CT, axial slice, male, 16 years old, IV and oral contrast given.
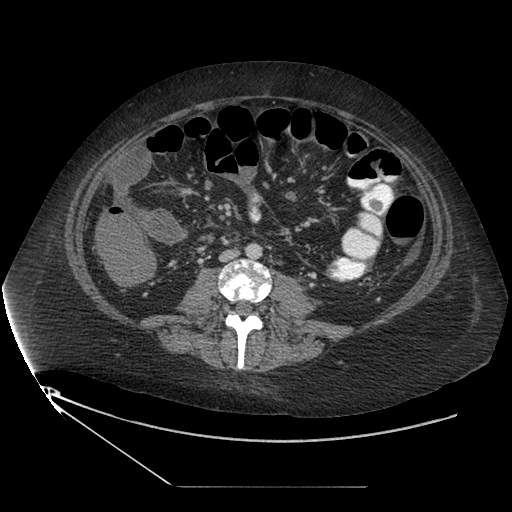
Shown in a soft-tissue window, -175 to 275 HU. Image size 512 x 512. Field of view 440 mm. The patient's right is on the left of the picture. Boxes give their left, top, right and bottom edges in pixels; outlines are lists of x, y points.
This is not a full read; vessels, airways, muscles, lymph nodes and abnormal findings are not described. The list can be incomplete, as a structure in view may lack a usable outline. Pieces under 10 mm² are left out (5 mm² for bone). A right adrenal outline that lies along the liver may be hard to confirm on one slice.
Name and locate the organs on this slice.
Large intestine at outline (109, 204) (120, 206) (137, 223) (144, 241) (153, 251) (156, 269) (147, 280) (141, 283) (130, 286) (116, 284) (97, 256) (94, 246) (96, 227) (102, 209); outline (400, 192) (414, 194) (422, 200) (426, 209) (426, 220) (423, 229) (413, 240) (403, 245) (395, 245) (390, 240) (386, 231) (384, 216) (391, 202). Small intestine at outline (228, 103) (244, 104) (254, 114) (269, 106) (319, 108) (363, 133) (371, 145) (389, 148) (400, 156) (403, 174) (393, 184) (391, 197) (381, 214) (383, 237) (368, 272) (350, 281) (336, 281) (322, 274) (329, 261) (342, 253) (339, 240) (353, 225) (353, 214) (361, 209) (358, 200) (361, 191) (343, 182) (353, 159) (346, 157) (341, 149) (333, 152) (320, 147) (312, 137) (294, 142) (288, 132) (277, 141) (270, 142) (255, 134) (253, 136) (260, 155) (254, 184) (264, 201) (260, 220) (254, 224) (248, 222) (246, 197) (242, 190) (231, 181) (210, 175) (204, 169) (201, 139) (186, 139) (181, 150) (174, 154) (152, 156) (146, 175) (129, 188) (131, 199) (139, 207) (147, 210) (163, 207) (174, 216) (185, 232) (181, 241) (169, 245) (152, 238) (134, 215) (112, 198) (112, 187) (105, 173) (117, 157) (170, 122) (181, 124) (186, 118) (198, 114) (212, 121) (217, 108). The bones are at outline (240, 259) (251, 259) (260, 264) (269, 273) (271, 288) (268, 294) (260, 301) (251, 301) (247, 299) (231, 301) (219, 289) (221, 281) (219, 275) (222, 269); outline (230, 313) (237, 314) (243, 321) (248, 316) (257, 316) (262, 324) (259, 329) (252, 329) (246, 337) (243, 366) (241, 368) (238, 367) (238, 346) (236, 331) (226, 323) (226, 318). Skin surface at outline (250, 60) (302, 62) (355, 76) (396, 100) (433, 137) (473, 203) (507, 292) (499, 333) (484, 365) (428, 395) (382, 411) (336, 419) (206, 411) (73, 373) (56, 371) (38, 375) (30, 369) (12, 332) (1, 285) (65, 164) (110, 113) (143, 89) (193, 68).